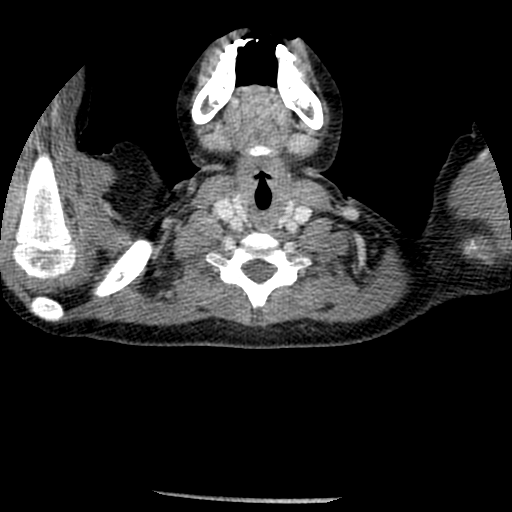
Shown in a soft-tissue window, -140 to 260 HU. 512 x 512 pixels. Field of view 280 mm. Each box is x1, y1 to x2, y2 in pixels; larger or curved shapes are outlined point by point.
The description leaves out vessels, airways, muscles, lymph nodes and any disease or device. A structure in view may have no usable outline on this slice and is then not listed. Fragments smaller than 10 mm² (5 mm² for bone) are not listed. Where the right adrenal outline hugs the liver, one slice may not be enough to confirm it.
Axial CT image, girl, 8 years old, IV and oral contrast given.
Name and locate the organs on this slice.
Spinal canal: x1=242 y1=259 x2=275 y2=280
Esophagus: x1=252 y1=211 x2=276 y2=231
Skeleton: outline [42, 158, 49, 161, 53, 171, 64, 225, 71, 238, 69, 243, 75, 250, 70, 252, 74, 254, 73, 264, 64, 273, 51, 277, 30, 275, 14, 257, 14, 250, 18, 245, 16, 235, 25, 201, 22, 197, 26, 196, 30, 176]; x1=32 y1=297 x2=62 y2=319; outline [137, 241, 145, 242, 150, 248, 150, 253, 143, 269, 121, 289, 107, 295, 99, 296, 97, 291, 102, 282, 122, 256]; outline [238, 39, 241, 40, 241, 43, 235, 48, 236, 53, 233, 58, 234, 88, 231, 96, 210, 120, 202, 124, 196, 123, 191, 112, 196, 96, 207, 82, 207, 79, 212, 76, 212, 72, 215, 70, 220, 59, 219, 53, 223, 53, 226, 45, 233, 44]; outline [237, 248, 245, 248, 254, 257, 245, 261, 240, 266, 240, 269, 245, 276, 259, 285, 265, 283, 278, 270, 274, 264, 264, 258, 275, 250, 284, 252, 286, 259, 289, 262, 293, 262, 292, 265, 294, 267, 298, 265, 303, 267, 297, 270, 297, 277, 292, 283, 274, 288, 268, 294, 263, 305, 254, 306, 244, 290, 237, 284, 225, 282, 220, 277, 220, 269, 211, 265, 206, 258, 212, 252, 216, 252, 230, 260]; x1=242 y1=233 x2=277 y2=249; x1=250 y1=146 x2=270 y2=155; outline [280, 45, 283, 45, 295, 56, 296, 59, 292, 63, 302, 73, 303, 82, 319, 100, 323, 119, 321, 126, 317, 129, 312, 129, 306, 125, 295, 111, 286, 107, 280, 95, 278, 83, 280, 58, 277, 56]
Outer skin contour: outline [233, 33, 242, 37, 236, 70, 239, 78, 247, 83, 262, 84, 274, 77, 277, 51, 286, 40, 299, 40, 318, 56, 333, 78, 342, 104, 341, 135, 330, 170, 331, 177, 345, 193, 403, 230, 417, 230, 424, 223, 430, 210, 434, 182, 454, 143, 466, 134, 477, 135, 491, 156, 510, 210, 510, 286, 495, 293, 451, 301, 374, 339, 331, 347, 139, 346, 58, 336, 21, 318, 1, 295, 1, 210, 22, 151, 47, 107, 73, 77, 87, 73, 91, 80, 91, 101, 83, 134, 85, 146, 91, 151, 102, 152, 118, 144, 133, 144, 148, 156, 162, 175, 169, 180, 180, 180, 191, 169, 176, 114, 180, 87, 203, 51, 217, 39]